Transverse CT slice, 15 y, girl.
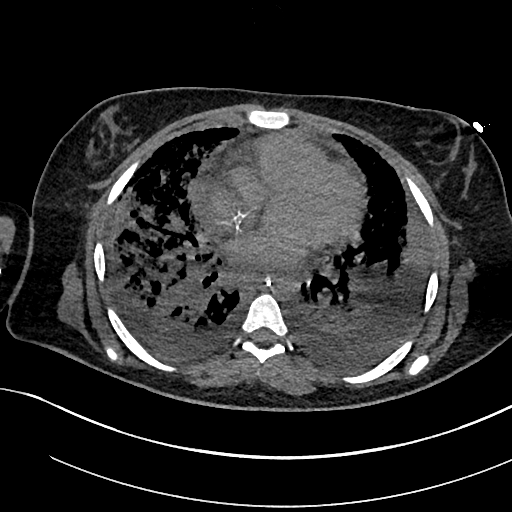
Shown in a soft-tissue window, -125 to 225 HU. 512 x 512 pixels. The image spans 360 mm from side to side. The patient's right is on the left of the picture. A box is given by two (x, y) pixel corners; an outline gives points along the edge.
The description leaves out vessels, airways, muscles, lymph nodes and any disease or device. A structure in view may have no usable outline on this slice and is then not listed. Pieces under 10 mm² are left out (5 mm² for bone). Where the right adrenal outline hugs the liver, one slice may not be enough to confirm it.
On this slice:
Right breast: outline (113, 103) (125, 108) (135, 118) (141, 131) (141, 142) (124, 160) (105, 171) (95, 173) (87, 167) (84, 161) (84, 144) (97, 114). Right lung at (126, 234)-(132, 239); outline (210, 128) (233, 128) (236, 133) (228, 139) (212, 142) (207, 148) (194, 143) (182, 160) (178, 162) (179, 166) (175, 172) (179, 171) (180, 173) (177, 185) (181, 193) (176, 194) (174, 189) (171, 194) (180, 205) (184, 204) (187, 207) (186, 218) (182, 218) (177, 207) (165, 213) (158, 211) (157, 202) (159, 200) (153, 195) (151, 196) (152, 201) (142, 201) (135, 187) (144, 176) (138, 173) (154, 153) (175, 138) (190, 132) (203, 132) with a hole (165, 165) (172, 170) (173, 178) (172, 186) (164, 191) (155, 187) (159, 184) (159, 170); outline (214, 297) (221, 306) (221, 312) (224, 314) (224, 319) (218, 323) (212, 318) (214, 313) (212, 311) (208, 312) (208, 305) (212, 298); (223, 293)-(238, 308). The heart is at outline (276, 129) (302, 130) (327, 139) (353, 162) (366, 186) (365, 212) (357, 235) (294, 277) (276, 270) (237, 272) (227, 267) (214, 253) (198, 219) (194, 201) (196, 181) (218, 149) (244, 132). The vertebral canal is at outline (260, 328) (267, 328) (271, 330) (275, 334) (275, 340) (269, 342) (254, 341) (251, 337) (251, 334). Esophagus at outline (267, 272) (273, 273) (277, 279) (276, 287) (270, 291) (263, 290) (259, 287) (260, 276). Left lung at outline (339, 135) (358, 140) (364, 146) (371, 148) (393, 169) (399, 180) (405, 203) (405, 222) (397, 231) (396, 239) (400, 250) (397, 264) (393, 268) (390, 268) (386, 258) (369, 263) (368, 256) (363, 250) (349, 260) (344, 255) (347, 250) (356, 250) (364, 243) (362, 229) (373, 214) (370, 211) (372, 196) (369, 193) (367, 176) (337, 139). Left breast at outline (460, 120) (466, 123) (473, 132) (476, 143) (477, 170) (467, 197) (465, 200) (457, 202) (441, 194) (434, 187) (432, 177) (438, 159) (450, 149) (454, 125) (456, 121). Bone: outline (98, 244) (101, 246) (104, 258) (104, 271) (102, 279) (99, 278) (94, 263) (94, 252); (107, 349)-(116, 358); outline (134, 164) (136, 164) (136, 166) (131, 176) (120, 192) (109, 203) (108, 197) (114, 184); outline (109, 310) (111, 310) (117, 316) (130, 335) (151, 357) (161, 364) (168, 366) (172, 369) (169, 370) (156, 367) (136, 355) (124, 343) (112, 325) (108, 314); (232, 338)-(239, 347); outline (245, 342) (250, 342) (258, 349) (263, 350) (269, 350) (276, 344) (279, 344) (283, 346) (284, 350) (280, 353) (275, 353) (267, 357) (261, 362) (250, 351) (245, 350) (242, 347) (242, 345); outline (264, 295) (270, 296) (277, 304) (281, 320) (286, 330) (281, 335) (276, 333) (265, 324) (260, 325) (251, 331) (248, 331) (243, 327) (248, 317) (252, 303) (257, 298); outline (254, 111) (282, 112) (287, 116) (287, 122) (278, 128) (259, 126) (250, 120) (250, 115); (288, 341)-(292, 349); outline (407, 342) (410, 342) (410, 346) (406, 354) (393, 367) (381, 375) (363, 382) (351, 382) (345, 379) (354, 378) (369, 372); outline (408, 179) (418, 188) (425, 198) (431, 211) (431, 223) (428, 221) (416, 201) (410, 189); (410, 356)-(427, 374); outline (433, 274) (435, 274) (437, 278) (437, 290) (433, 301) (426, 310) (426, 292) (430, 277). The body surface (skin) is at outline (176, 86) (355, 96) (438, 110) (468, 122) (491, 151) (510, 201) (510, 339) (440, 383) (376, 405) (332, 411) (244, 411) (171, 399) (15, 337) (0, 312) (1, 201) (20, 206) (31, 202) (52, 151) (93, 106) (119, 94).